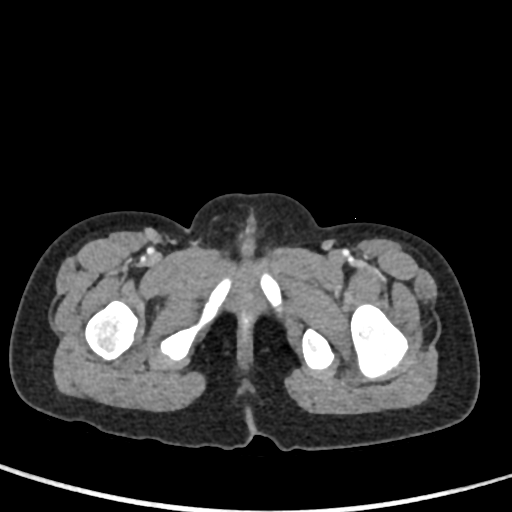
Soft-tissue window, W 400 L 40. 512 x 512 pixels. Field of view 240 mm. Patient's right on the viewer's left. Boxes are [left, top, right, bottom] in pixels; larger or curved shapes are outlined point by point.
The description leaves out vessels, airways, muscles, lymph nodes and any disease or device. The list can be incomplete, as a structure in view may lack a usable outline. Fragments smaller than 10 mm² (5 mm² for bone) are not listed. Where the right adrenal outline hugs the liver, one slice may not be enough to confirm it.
Axial CT image, 3-year-old female, contrast given.
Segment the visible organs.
- Right proximal femur: [85, 300, 138, 360]
- Left proximal femur: outline 363,303 378,307 408,341 408,347 402,360 377,378 368,377 360,371 350,334 352,315 356,308
- Other bones: outline 225,279 230,282 229,289 225,297 218,306 215,314 196,332 187,353 178,360 174,360 167,354 165,354 161,350 161,343 179,331 197,325 200,322 205,306 209,301 212,292; [260, 274, 280, 306]; [302, 329, 333, 369]
- Outer skin contour: outline 240,192 269,192 286,196 303,206 321,226 371,222 399,228 430,244 453,271 475,333 479,389 471,410 450,427 383,447 341,453 310,453 284,449 266,441 255,441 235,449 179,449 154,441 128,441 80,423 51,419 30,407 14,385 8,352 20,299 46,249 75,224 108,212 149,212 187,227 207,202